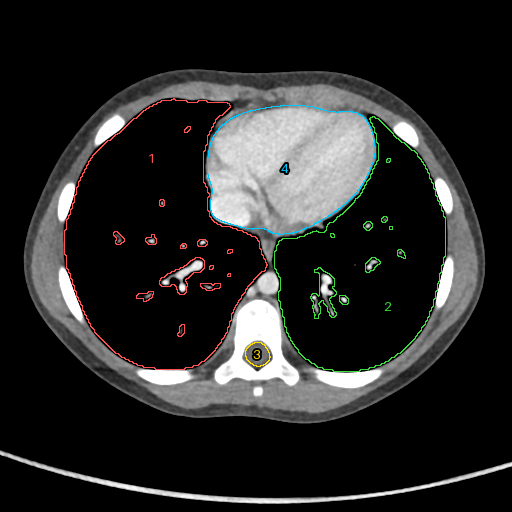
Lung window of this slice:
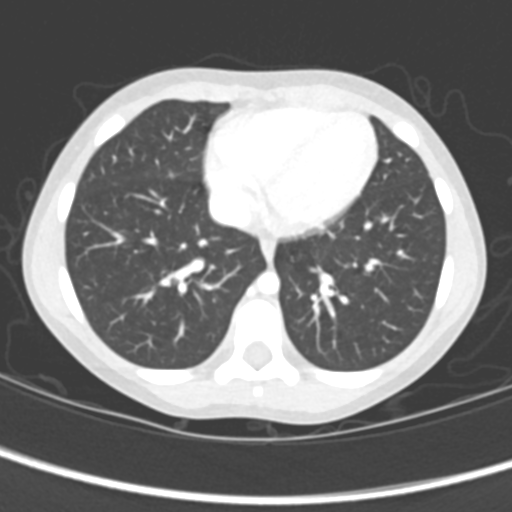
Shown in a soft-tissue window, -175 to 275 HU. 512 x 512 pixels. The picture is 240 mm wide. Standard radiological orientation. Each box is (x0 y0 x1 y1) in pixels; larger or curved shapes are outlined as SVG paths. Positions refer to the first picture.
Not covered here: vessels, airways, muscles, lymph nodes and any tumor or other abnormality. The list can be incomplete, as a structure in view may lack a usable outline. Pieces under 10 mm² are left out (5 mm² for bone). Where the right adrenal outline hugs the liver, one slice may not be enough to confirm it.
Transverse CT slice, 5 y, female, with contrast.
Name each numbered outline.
1: right lung
2: left lung
3: spinal canal
4: heart
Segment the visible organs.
- Right lung: outline M173 98L188 102L229 103L230 107L215 120L203 152V181L209 193L207 209L218 224L255 236L267 265L241 296L231 314L227 332L204 361L184 369H155L121 357L90 326L66 268L64 230L78 181L92 155L143 110L161 100Z with a hole M196 257L204 261V267L185 279L187 285L183 294L174 284L162 286L159 283L162 277Z
- Heart: outline M280 105H305L362 115L371 128L375 146L373 162L365 180L340 208L296 232L272 233L263 228L240 227L215 218L210 210L212 189L207 174L208 150L213 135L222 124L238 114Z
- Spinal canal: (245 342 270 366)
- Esophagus: (262 240 273 258)
- Left lung: outline M372 116L414 150L425 165L445 217V256L433 306L415 338L400 353L380 365L359 371H333L317 367L305 359L286 332L278 300L280 278L274 268V251L282 238H296L316 230L323 232L327 224L360 194L378 159L376 134L369 119Z with a hole M372 257L380 262L367 272L365 264Z with a hole M319 267L334 279L332 288L336 293L329 298L336 313L333 317L322 300L318 303V317H314L310 297L313 293L319 295V273L314 271Z
- Bones: (58 183 74 220); outline M61 268L65 270L69 278L71 287L81 312V320H79L71 312L62 295L59 285V271Z; (95 115 124 144); (138 370 190 384); outline M252 300L266 301L277 311L281 352L298 375L297 381L292 385L276 376L268 379L249 380L233 377L223 384L218 383L215 379L216 371L230 359L234 352L236 315Z with a hole M254 340L263 341L270 348L273 356L272 360L259 371L254 370L242 359L244 348Z; (254 387 262 395); (315 370 380 388); (394 122 418 146); (435 178 452 212); outline M449 257L453 263L452 282L445 301L442 305L438 307L436 304L438 288L444 264Z
- Skin surface: outline M186 69L232 72L317 70L356 76L402 100L441 142L461 176L479 223L484 249V277L475 307L462 329L445 351L409 383L367 407L326 421L298 423L241 416H183L152 407L108 383L83 364L46 324L29 293L23 258L30 220L54 166L78 130L111 97L150 76Z